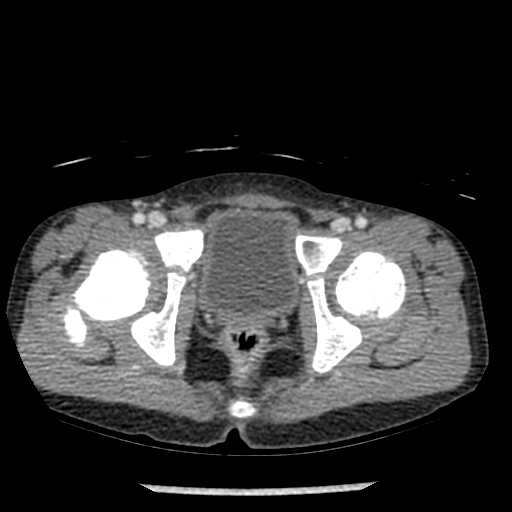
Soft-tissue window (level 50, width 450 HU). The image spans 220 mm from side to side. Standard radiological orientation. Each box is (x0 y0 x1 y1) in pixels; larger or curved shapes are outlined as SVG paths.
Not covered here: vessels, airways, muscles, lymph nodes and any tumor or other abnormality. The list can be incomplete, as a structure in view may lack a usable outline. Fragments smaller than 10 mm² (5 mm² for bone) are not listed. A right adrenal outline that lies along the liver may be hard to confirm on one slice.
Transverse CT slice, 5 y, male, IV and oral contrast given.
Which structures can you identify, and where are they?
- Right femoral head: outline M118 248L133 250L145 259L154 281L153 293L140 310L115 320L98 321L82 312L80 316L85 328V344L77 345L66 330V311L95 260L104 252Z
- Urinary bladder: outline M225 209L284 213L297 220L298 225L291 238L297 302L290 313L250 319L206 311L202 307L208 221L213 212Z
- Rectum: (223 320 268 371)
- Left femoral head: outline M368 251L378 252L391 258L400 266L404 274L403 302L397 313L388 319L363 320L347 311L339 303L336 295V283L348 263L356 255Z
- Other bones: outline M171 272L183 276L185 282L179 293L178 310L174 325L175 359L172 364L166 366L159 364L140 347L132 336L131 326L134 321L142 316L150 312L159 313L162 310L167 297V275Z; (155 229 203 271); (231 401 254 416); (295 235 342 275); outline M319 277L323 279L325 300L330 313L334 317L340 316L354 325L361 334V341L335 365L324 372L317 371L312 366L317 345V325L312 295L307 283Z
- Skin surface: outline M225 172L289 175L330 192L418 214L453 234L473 264L486 327L487 358L475 384L452 403L415 421L346 441L291 449H261L236 440L204 447L175 445L104 429L55 409L30 376L7 313L14 268L30 234L50 216L73 206L142 196L193 178Z